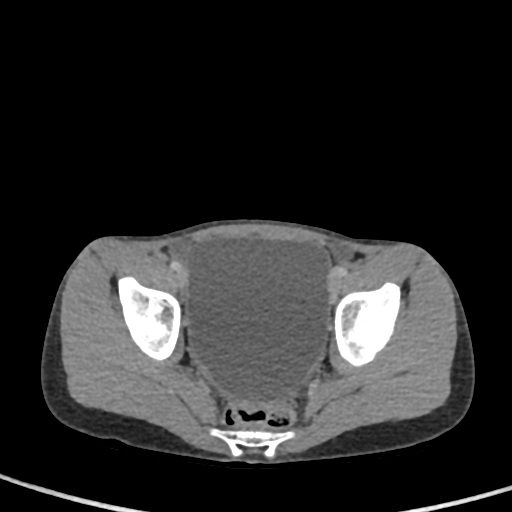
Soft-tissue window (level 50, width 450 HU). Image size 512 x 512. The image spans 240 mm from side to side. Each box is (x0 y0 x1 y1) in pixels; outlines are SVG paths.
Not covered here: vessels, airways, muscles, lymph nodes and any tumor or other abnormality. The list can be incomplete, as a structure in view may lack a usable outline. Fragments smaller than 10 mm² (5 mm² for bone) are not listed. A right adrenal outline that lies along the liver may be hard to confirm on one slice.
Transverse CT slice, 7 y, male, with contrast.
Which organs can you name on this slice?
Urinary bladder and rectum.
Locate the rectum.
Outline M275 404H285L294 409L295 420L288 427L283 429H271L256 425L229 427L222 420V412L229 405L265 407Z.
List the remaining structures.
Urinary bladder: outline M214 235L305 239L319 244L329 255V323L325 346L305 382L285 398L260 404L235 400L209 380L194 356L186 317V256L196 241Z
Skeleton: outline M124 277H132L144 287L165 292L178 303L180 323L176 342L171 353L161 360L151 357L140 348L125 322L118 285L119 280Z; outline M212 430H218L220 432L226 433L247 431L283 434L287 432H292L293 435L279 442L276 445L273 454L270 456L266 455L265 453L269 447L268 445H245L241 443L235 444V446L241 452L238 455H234L228 443L221 437L213 435L211 433Z; outline M388 282L399 288V307L393 330L384 346L370 361L354 365L344 358L338 349L335 334L336 309L348 294L373 291Z
Outer skin contour: outline M230 219L307 224L349 236L406 242L431 255L457 291L471 339L474 387L470 403L460 420L433 439L401 449L269 465L212 461L151 451L82 433L59 420L49 408L42 390V349L57 290L80 252L107 236L154 235Z